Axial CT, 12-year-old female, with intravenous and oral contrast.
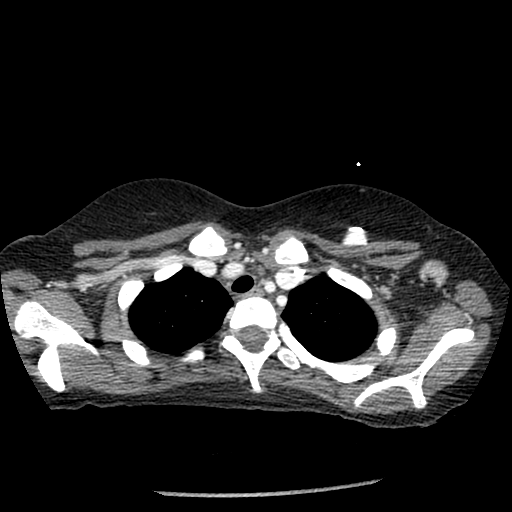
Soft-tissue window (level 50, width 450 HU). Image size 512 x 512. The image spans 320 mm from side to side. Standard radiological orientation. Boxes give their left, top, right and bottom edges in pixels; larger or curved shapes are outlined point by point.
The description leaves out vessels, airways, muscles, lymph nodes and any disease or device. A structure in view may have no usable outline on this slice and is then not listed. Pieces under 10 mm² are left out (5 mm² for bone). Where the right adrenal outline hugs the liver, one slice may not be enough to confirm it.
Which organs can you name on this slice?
Vertebral canal, right lung, left lung and esophagus.
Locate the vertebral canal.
At left=237, top=324, right=268, bottom=351.
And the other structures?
- Right lung: outline (185, 268) (219, 283) (231, 304) (218, 328) (202, 341) (174, 353) (160, 351) (136, 334) (130, 324) (130, 309) (146, 287) (164, 282); area 23.1 cm²
- Left lung: outline (317, 277) (328, 278) (352, 292) (371, 311) (375, 321) (375, 332) (370, 343) (347, 359) (323, 359) (309, 351) (282, 315) (290, 293); area 21.5 cm²
- Esophagus: left=243, top=286, right=263, bottom=297
- Bone: outline (28, 301) (37, 302) (51, 315) (71, 326) (97, 352) (96, 354) (82, 345) (72, 345) (70, 343) (59, 344) (56, 347) (64, 384) (64, 388) (60, 391) (51, 387) (38, 372) (39, 359) (48, 345) (38, 336) (23, 337) (24, 331) (18, 332) (15, 328) (14, 321) (18, 314) (17, 312); left=118, top=280, right=143, bottom=309; outline (125, 339) (134, 341) (144, 348) (145, 355) (149, 361) (147, 364) (137, 364) (126, 354) (123, 348) (122, 341); outline (171, 263) (181, 263) (181, 267) (165, 279) (158, 281) (156, 280) (154, 278) (154, 273) (163, 270) (168, 264); left=184, top=350, right=203, bottom=361; left=189, top=226, right=226, bottom=257; left=193, top=260, right=215, bottom=275; outline (251, 297) (263, 298) (271, 304) (276, 313) (276, 322) (272, 329) (276, 334) (280, 333) (282, 323) (314, 357) (334, 364) (369, 364) (373, 366) (371, 372) (360, 379) (341, 382) (323, 369) (312, 367) (299, 359) (299, 366) (292, 369) (277, 355) (280, 349) (288, 347) (279, 334) (277, 336) (279, 345) (259, 369) (257, 379) (260, 389) (255, 390) (243, 364) (221, 343) (227, 335) (232, 335) (242, 348) (250, 353) (259, 353) (264, 349) (271, 328) (251, 324) (235, 330) (230, 326) (230, 318) (227, 316) (239, 301); left=275, top=237, right=308, bottom=264; outline (331, 267) (361, 280) (371, 290) (371, 297) (365, 298) (353, 290) (335, 281) (328, 273) (328, 270); outline (456, 328) (467, 328) (471, 330) (473, 332) (473, 337) (467, 343) (456, 344) (449, 347) (425, 373) (421, 383) (422, 394) (425, 398) (423, 406) (417, 407) (413, 402) (411, 394) (402, 385) (392, 385) (388, 388) (374, 392) (358, 405) (355, 404) (355, 399) (370, 385) (389, 378) (408, 374) (415, 370) (427, 357) (442, 336) (446, 332); left=377, top=327, right=395, bottom=355
- Body surface (skin): outline (147, 178) (188, 182) (244, 206) (269, 204) (322, 186) (360, 184) (405, 198) (462, 233) (482, 250) (509, 289) (495, 344) (471, 392) (458, 406) (429, 425) (394, 429) (372, 427) (310, 411) (199, 405) (62, 409) (51, 405) (32, 379) (12, 333) (1, 298) (1, 248) (25, 236) (54, 228) (117, 186)